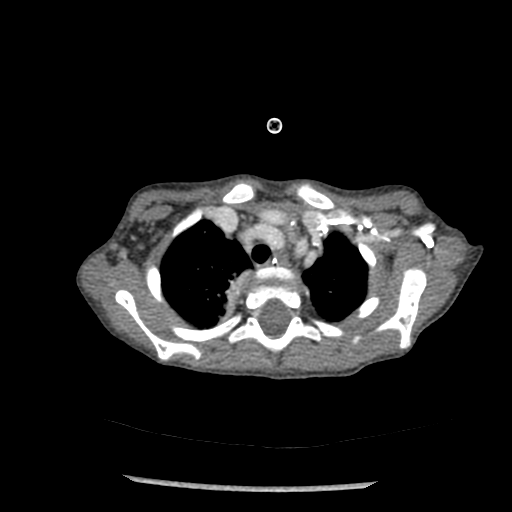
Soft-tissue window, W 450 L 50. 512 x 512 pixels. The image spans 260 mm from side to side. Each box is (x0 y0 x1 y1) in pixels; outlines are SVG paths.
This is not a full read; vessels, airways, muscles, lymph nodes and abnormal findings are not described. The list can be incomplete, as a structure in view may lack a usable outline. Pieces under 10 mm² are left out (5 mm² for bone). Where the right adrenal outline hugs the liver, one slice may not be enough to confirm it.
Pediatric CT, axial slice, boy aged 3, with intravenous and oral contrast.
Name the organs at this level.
Right lung, spinal canal, esophagus and left lung.
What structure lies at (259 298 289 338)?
Spinal canal.
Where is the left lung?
Outline M332 232L342 234L357 249L367 265L365 297L360 305L338 321H328L317 313L310 299V290L302 279V273L323 254L324 241Z.
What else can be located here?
Right lung: outline M202 219L213 222L227 237L236 238L254 265L229 282L225 291V313L218 322L199 329L177 314L166 301L159 265L172 240Z
Esophagus: (271 252 288 265)
Skeleton: outline M119 290H125L132 296L138 317L152 334L166 342L189 344L200 353V356L196 358L193 354L189 352L175 351L166 359H162L158 355V352L153 342L134 319L133 316L116 300L115 296Z; (147 269 160 300); outline M199 210L201 212V216L198 220L176 234H173L174 229L179 224Z; outline M236 316H239V320L228 331L203 341L184 339L179 336L175 330V328H186L191 330H209Z; (223 184 253 203); outline M252 317L256 319L263 333L270 339H276L281 337L285 333L294 317L299 318L305 326H311L317 330L320 339L318 340L304 335H295L279 349H273L268 347L255 337H244L235 341H230V335L238 328L245 325L248 319Z; (246 288 299 308); (257 267 291 278); outline M303 186H307L327 197L332 202V206L318 208L309 204L298 194V190Z; (316 322 340 336); (360 245 375 263); (360 297 377 317); outline M411 269L422 271L425 275L426 284L419 297L417 313L409 333V343L405 347H401V332L399 329L393 327L383 329L378 328L392 318L397 312L404 275L407 270Z
Outer skin contour: outline M239 174L271 179H310L355 189L383 185L407 187L476 247L477 261L452 304L406 352L348 375L274 379L206 373L159 363L121 341L102 324L80 290V268L111 234L131 198L142 188L162 182L201 181Z